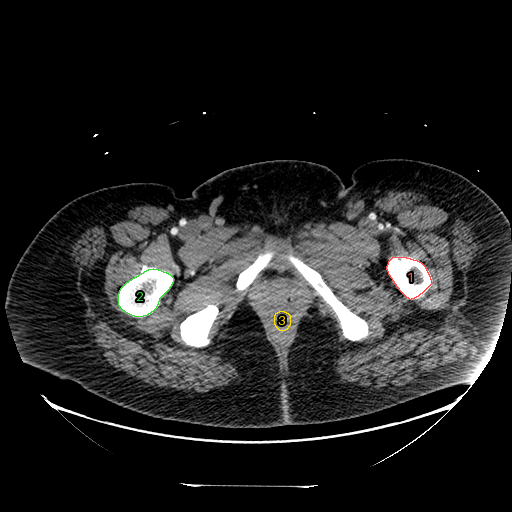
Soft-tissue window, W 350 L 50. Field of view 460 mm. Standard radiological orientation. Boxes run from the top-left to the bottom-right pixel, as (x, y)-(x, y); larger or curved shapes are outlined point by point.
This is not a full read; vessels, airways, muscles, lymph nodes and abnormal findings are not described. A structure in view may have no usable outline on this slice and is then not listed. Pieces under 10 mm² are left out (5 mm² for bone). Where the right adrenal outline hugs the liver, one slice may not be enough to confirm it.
Axial CT image, girl aged 15, with intravenous contrast.
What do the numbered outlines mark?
1: left proximal femur
2: right proximal femur
3: rectum
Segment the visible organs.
| Organ or tissue | Where |
|---|---|
| Right proximal femur | (118, 268)-(173, 316); 14.8 cm² |
| Rectum | (274, 311)-(290, 330); 2.3 cm² |
| Left proximal femur | (386, 256)-(432, 299); 10.9 cm² |
| Other bones | (142, 266)-(147, 270); (180, 305)-(218, 346); outline (265, 254) (270, 254) (270, 258) (266, 265) (257, 274) (251, 283) (244, 289) (239, 289) (237, 287) (239, 275) (253, 264) (259, 256) (263, 256); outline (291, 257) (297, 259) (317, 272) (334, 296) (352, 313) (366, 323) (368, 326) (368, 333) (365, 336) (355, 340) (345, 336) (336, 312) (299, 271) (291, 261) |
| Skin surface | outline (391, 158) (427, 162) (462, 175) (499, 206) (511, 226) (511, 287) (502, 325) (489, 361) (468, 387) (433, 393) (351, 421) (284, 425) (263, 431) (215, 430) (159, 421) (133, 413) (92, 395) (71, 381) (32, 367) (22, 358) (5, 306) (9, 281) (34, 237) (56, 212) (72, 200) (101, 188) (135, 182) (164, 184) (186, 196) (225, 170) (269, 160) (313, 162) (347, 180) (359, 166) |